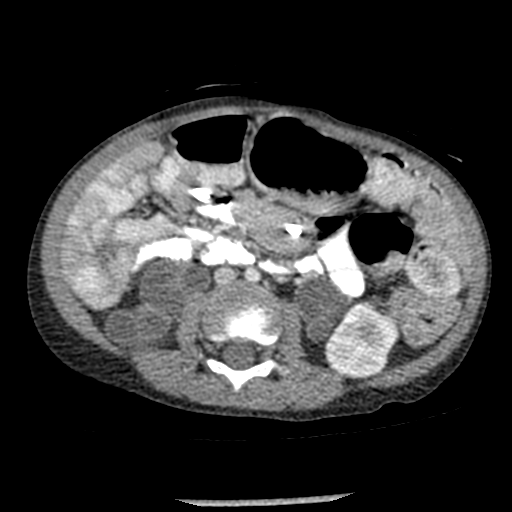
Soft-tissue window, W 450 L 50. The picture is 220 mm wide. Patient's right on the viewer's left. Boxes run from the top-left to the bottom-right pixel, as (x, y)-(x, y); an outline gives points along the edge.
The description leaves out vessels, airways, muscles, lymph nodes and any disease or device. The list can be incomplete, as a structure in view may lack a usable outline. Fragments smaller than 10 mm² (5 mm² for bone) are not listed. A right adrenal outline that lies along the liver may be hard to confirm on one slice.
Axial CT image, boy, 2 years old, IV and oral contrast given.
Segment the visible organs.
Small intestine: outline (149, 140) (162, 144) (193, 181) (210, 188) (253, 190) (281, 204) (315, 213) (333, 213) (350, 208) (385, 211) (400, 208) (412, 218) (415, 234) (437, 240) (443, 251) (455, 261) (461, 276) (460, 291) (456, 295) (439, 298) (420, 290) (398, 272) (383, 281) (371, 279) (357, 297) (349, 298) (322, 274) (282, 276) (254, 265) (218, 266) (160, 256) (129, 281) (118, 304) (108, 309) (92, 310) (72, 292) (60, 269) (59, 246) (64, 226) (76, 198) (91, 176) (119, 153); 62.8 cm². The right kidney is at outline (142, 303) (152, 308) (163, 309) (173, 320) (171, 331) (154, 342) (120, 344) (109, 340) (104, 332) (104, 324) (107, 318) (115, 310) (132, 308); 4.1 cm². The large intestine is at outline (221, 112) (243, 112) (256, 116) (247, 139) (243, 161) (246, 182) (237, 188) (215, 187) (195, 180) (176, 160) (168, 143) (167, 131) (177, 124); outline (375, 150) (397, 152) (439, 183) (452, 199) (463, 221) (470, 255) (471, 279) (466, 288) (463, 287) (459, 264) (438, 239) (417, 233) (414, 230) (414, 218) (399, 205) (387, 208) (366, 195) (373, 176); outline (398, 286) (409, 286) (439, 300) (460, 298) (463, 303) (461, 313) (453, 325) (431, 346) (421, 350) (411, 349) (405, 343) (388, 304) (390, 293); 25.7 cm². Stomach at outline (275, 113) (299, 117) (361, 146) (371, 158) (371, 175) (365, 192) (345, 207) (316, 211) (283, 202) (257, 188) (247, 168) (248, 143) (254, 128); 16.8 cm². The left kidney is at outline (358, 303) (366, 304) (378, 312) (387, 314) (397, 331) (395, 345) (384, 365) (369, 377) (346, 375) (337, 371) (329, 364) (324, 354) (332, 332) (351, 307); 7.3 cm². Bones: outline (210, 359) (220, 362) (232, 370) (239, 371) (249, 369) (267, 360) (271, 360) (275, 365) (266, 375) (253, 376) (246, 380) (237, 389) (235, 389) (234, 385) (223, 373) (218, 373) (211, 369) (207, 363) (207, 361); outline (252, 306) (255, 309) (261, 308) (263, 310) (263, 313) (267, 317) (268, 316) (266, 320) (272, 331) (272, 334) (277, 336) (272, 343) (263, 344) (253, 339) (241, 337) (238, 335) (228, 337) (220, 341) (212, 339) (212, 335) (221, 333) (224, 334) (226, 332) (225, 328) (229, 317) (237, 316) (241, 311) (245, 311). Skin surface: outline (218, 96) (254, 97) (288, 107) (312, 109) (389, 134) (437, 160) (467, 192) (488, 238) (491, 256) (489, 294) (481, 322) (465, 356) (431, 392) (413, 401) (364, 414) (312, 421) (211, 415) (171, 407) (93, 379) (66, 365) (45, 344) (28, 302) (27, 267) (36, 225) (57, 184) (85, 154) (123, 128) (167, 108).